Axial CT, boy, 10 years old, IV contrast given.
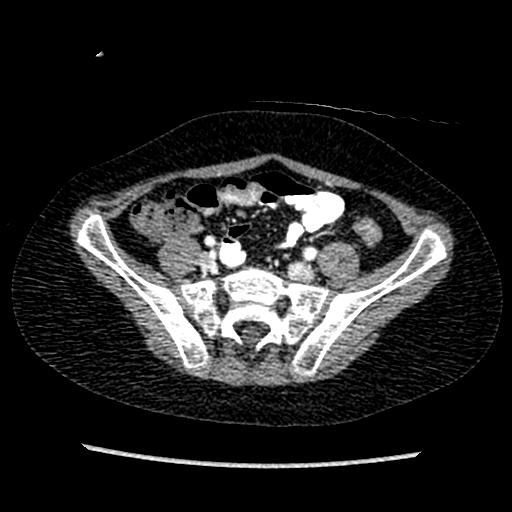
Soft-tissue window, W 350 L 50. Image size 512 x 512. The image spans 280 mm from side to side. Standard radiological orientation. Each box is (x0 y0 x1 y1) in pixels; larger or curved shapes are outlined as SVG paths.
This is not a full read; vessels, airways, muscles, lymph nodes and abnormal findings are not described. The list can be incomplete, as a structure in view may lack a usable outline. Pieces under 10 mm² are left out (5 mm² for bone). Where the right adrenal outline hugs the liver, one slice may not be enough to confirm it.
Anatomy:
[{"structure": "small intestine", "location": ["outline M268 170L281 171L313 188L341 197L344 202L342 212L330 223L304 232L294 245L279 249L277 244L285 238L288 227L302 219V211L291 203L279 204L273 208L222 206L217 212L207 215L185 197L188 188L200 182L214 185L228 176L248 178Z", "(219 222 250 266)"]},
{"structure": "large intestine", "location": ["outline M169 188L177 191L199 213V220L205 229L197 233L174 235L159 243L134 227L130 219V209L139 200L160 202L162 195Z", "(351 215 383 247)"]},
{"structure": "bones", "location": ["outline M91 215L100 217L116 253L136 275L173 294L182 309V315L199 335L210 356L208 367L188 368L175 341L150 305L123 276L77 241L78 231Z", "outline M244 266H251L280 279H289L293 285L327 288L329 299L312 322L308 323L300 317L289 321L288 333L298 338L294 342H288L282 333L279 343L268 341L257 347L271 331L270 326L264 321L241 317L231 326L241 341L238 342L222 335L221 325L226 315L237 308L260 305L274 312L282 322L287 316L295 315L290 296L278 294L267 304L252 299L234 300L223 289L213 297L219 322L215 331L209 335L193 317L194 308L183 302L182 285L210 282L219 275H234L243 270Z", "outline M425 230L435 232L439 236L445 256L415 277L370 302L332 342L315 372L311 375L302 372L293 363L294 355L323 321L333 299L342 293L368 290L394 274L410 256Z"]},
{"structure": "skin surface", "location": ["outline M228 110L310 111L345 119L394 147L468 206L491 247L502 290L497 332L488 350L472 369L429 395L357 421L319 427H258L183 419L112 401L72 383L30 348L14 316L12 274L26 235L52 197L67 181L87 168L127 152L188 120Z"]}]